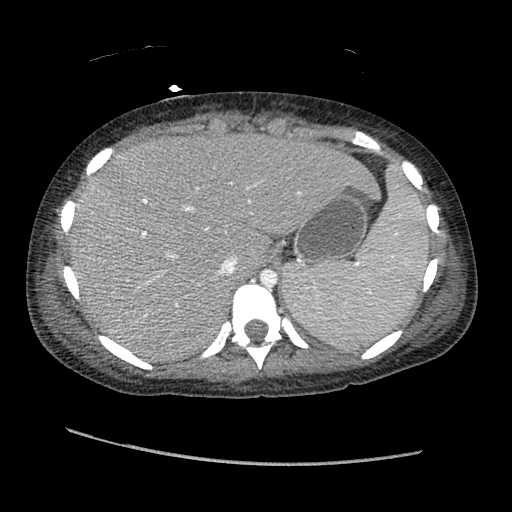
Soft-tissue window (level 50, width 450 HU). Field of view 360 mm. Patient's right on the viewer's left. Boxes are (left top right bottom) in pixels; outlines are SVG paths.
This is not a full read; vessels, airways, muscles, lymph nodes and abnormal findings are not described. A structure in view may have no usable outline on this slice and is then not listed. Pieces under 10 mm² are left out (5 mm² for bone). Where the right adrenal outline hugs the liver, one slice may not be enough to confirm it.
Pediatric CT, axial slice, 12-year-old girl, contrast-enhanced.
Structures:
| Structure | Location |
|---|---|
| Liver | outline M218 132L264 134L344 153L369 170L380 197L375 199L351 187H344L325 199L291 232L264 267L235 288L223 323L209 344L178 360L144 359L105 335L84 305L71 253L76 208L91 179L124 150L153 138Z |
| Spinal canal | (244 319 267 341) |
| Spleen | outline M390 164L401 169L422 209L428 235L423 277L411 306L390 330L362 349H340L314 337L292 314L284 298V267L290 261L307 265L325 260L353 261L355 252L367 237L388 197L385 172Z |
| Stomach | outline M338 196H348L363 208L365 215L363 235L358 244L345 255L327 256L307 262L295 251L298 229L321 206Z |
| Bones | (61 201 76 231); (63 267 78 298); outline M107 148H110L112 150L109 158L101 167L88 174V164L97 154Z; outline M100 336H105L122 346L138 359L149 364L151 368L145 369L139 367L113 354L100 341Z; outline M249 283L259 285L270 293L280 320L286 318L306 346L296 345L281 324L278 330L280 337L271 341L268 325L261 319L250 318L243 324V330L248 338V342L244 346L232 340L235 335L232 328L225 338L221 349L212 355L205 356L204 352L217 337L222 325L226 322L232 323L233 299L236 290Z; outline M268 345H270L269 350L264 357L262 366L259 368L247 349L249 347L264 348Z; outline M356 132H360L371 138L379 146V149L376 150L354 143L353 139L356 136Z; outline M397 331L401 332L399 337L387 349L370 358L365 359L362 357V355L376 342L387 335Z; outline M404 162L411 164L420 175L422 179L420 189L416 187L408 179L401 168Z; (423 259 437 290); (425 205 439 232) |
| Skin surface | outline M241 91L301 94L355 106L402 128L435 157L461 203L477 272L473 316L463 335L451 348L425 363L335 391L232 399L121 393L82 377L43 346L28 312L26 262L40 202L62 163L91 133L130 110L178 93Z |